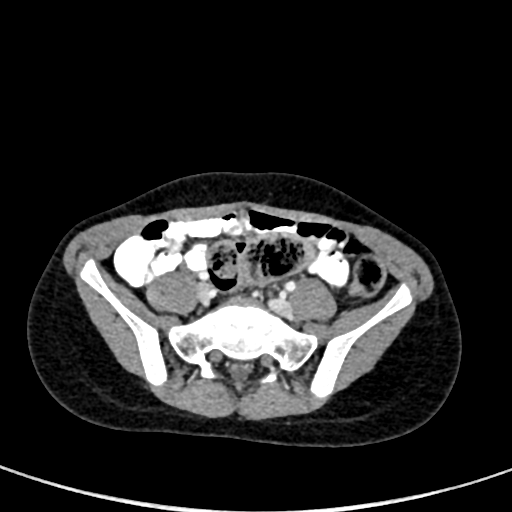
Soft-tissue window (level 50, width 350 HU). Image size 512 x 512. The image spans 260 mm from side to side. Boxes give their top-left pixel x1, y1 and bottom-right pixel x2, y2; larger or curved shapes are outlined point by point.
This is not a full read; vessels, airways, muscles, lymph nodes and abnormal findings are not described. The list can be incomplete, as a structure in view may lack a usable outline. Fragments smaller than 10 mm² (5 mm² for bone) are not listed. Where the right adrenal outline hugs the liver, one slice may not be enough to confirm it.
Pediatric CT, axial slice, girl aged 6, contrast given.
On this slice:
Small intestine: outline [245, 207, 295, 220, 331, 222, 354, 234, 373, 252, 354, 258, 347, 283, 342, 288, 329, 285, 317, 274, 308, 273, 308, 267, 319, 255, 318, 247, 312, 240, 285, 230, 212, 240, 205, 246, 204, 270, 171, 269, 144, 286, 130, 285, 114, 267, 113, 255, 117, 246, 154, 218, 195, 220]
Large intestine: outline [277, 231, 292, 233, 316, 246, 317, 256, 302, 272, 230, 294, 221, 293, 212, 285, 205, 259, 208, 244, 219, 239]; x1=347 y1=254 x2=387 y2=298
Bones: outline [89, 260, 93, 260, 107, 288, 120, 303, 157, 332, 159, 349, 166, 373, 165, 380, 160, 384, 155, 385, 146, 377, 138, 342, 131, 327, 112, 304, 81, 277, 80, 274, 86, 262]; outline [234, 305, 259, 308, 296, 332, 314, 336, 317, 343, 315, 348, 298, 367, 290, 370, 281, 367, 280, 362, 269, 353, 238, 358, 212, 348, 204, 353, 204, 359, 213, 376, 204, 377, 198, 363, 186, 360, 176, 351, 169, 338, 170, 330]; outline [403, 284, 409, 290, 411, 297, 410, 302, 382, 318, 358, 336, 349, 347, 343, 359, 331, 391, 322, 397, 316, 395, 311, 390, 311, 386, 328, 343, 335, 337, 350, 332, 371, 319, 389, 302]
Skin surface: outline [219, 171, 282, 172, 321, 181, 396, 224, 431, 252, 455, 306, 461, 334, 461, 355, 451, 390, 429, 420, 405, 435, 379, 443, 352, 447, 295, 447, 221, 437, 110, 429, 72, 414, 47, 391, 30, 356, 27, 319, 36, 285, 62, 238, 82, 220, 166, 182, 192, 174]